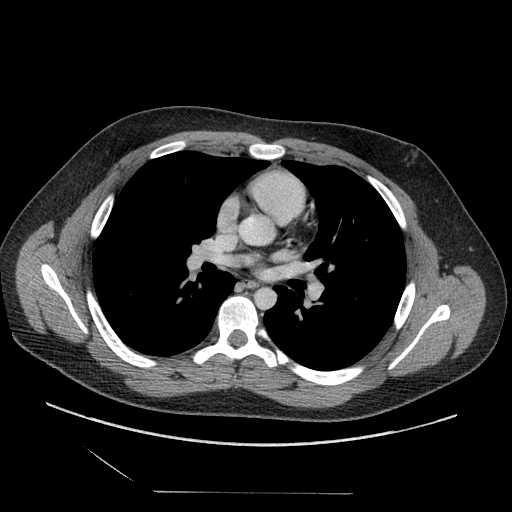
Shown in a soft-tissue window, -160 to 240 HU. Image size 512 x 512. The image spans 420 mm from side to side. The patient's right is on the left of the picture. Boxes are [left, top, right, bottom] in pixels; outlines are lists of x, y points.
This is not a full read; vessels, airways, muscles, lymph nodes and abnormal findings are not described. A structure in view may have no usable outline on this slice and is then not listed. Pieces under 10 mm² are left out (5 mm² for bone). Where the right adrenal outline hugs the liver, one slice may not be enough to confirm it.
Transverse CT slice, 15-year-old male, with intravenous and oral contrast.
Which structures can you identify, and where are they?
| Label | Position |
|---|---|
| Spinal canal | [227, 330, 247, 346] |
| Right lung | outline 184,151 219,158 262,160 267,164 238,183 223,199 217,210 213,232 192,243 185,259 187,275 180,281 179,290 197,280 204,263 212,264 216,271 228,272 235,281 231,292 219,304 207,334 192,347 178,353 153,355 125,343 108,320 94,286 94,252 116,200 129,180 147,162 with a hole 199,280 202,283 200,290 197,288 with a hole 181,295 184,298 176,304 175,301 |
| Left lung | outline 286,160 350,170 381,197 401,233 405,281 393,318 381,338 362,357 344,367 314,369 299,363 274,342 264,323 266,311 278,301 277,286 296,292 289,284 291,280 304,283 302,296 297,298 306,310 322,306 324,303 320,297 326,286 316,271 325,262 327,274 336,268 323,255 309,260 305,257 316,239 320,216 314,194 284,166 with a hole 340,218 342,224 338,236 330,247 with a hole 298,307 304,316 299,323 293,313 |
| Heart | outline 271,166 284,168 306,187 315,207 315,225 307,247 298,257 272,269 249,272 229,265 222,258 214,241 215,221 220,206 234,189 |
| Esophagus | [242, 279, 258, 287] |
| Bones | outline 44,264 49,266 55,273 61,288 69,298 76,315 85,327 85,331 79,326 74,319 68,305 61,295 46,283 41,269 42,265; outline 89,293 96,301 105,320 124,346 134,354 150,360 154,363 153,365 146,367 130,363 120,357 107,344 96,326 89,309; outline 107,192 113,194 113,200 109,213 99,233 97,235 93,235 91,231 92,223 104,202; outline 173,142 183,142 183,145 175,151 164,153 156,157 151,156 151,154 156,149 164,144 170,144; outline 237,296 249,300 255,309 257,323 253,336 257,344 261,348 269,350 276,359 278,358 279,351 287,358 287,361 280,363 276,359 276,364 271,367 262,357 254,353 241,358 231,358 221,352 209,356 201,363 194,360 198,352 218,342 220,337 220,328 218,325 220,309 227,300 with a hole 236,328 245,332 248,341 245,345 235,350 227,344 226,338; [250, 144, 282, 158]; [260, 330, 265, 336]; outline 297,366 301,366 318,372 332,372 355,368 359,368 361,370 355,376 344,382 333,385 326,385 316,383 302,377 294,371 294,368; outline 369,177 382,184 395,198 403,214 405,221 405,224 403,226 399,223 389,205 370,181; outline 441,305 446,305 449,308 449,316 444,320 432,322 423,331 412,348 394,366 390,367 390,365 396,358 415,339 422,327; outline 410,284 412,284 414,287 413,302 406,318 398,327 395,321 396,312 402,296 |
| Skin surface | outline 166,106 204,106 261,118 346,124 385,134 422,150 450,183 491,247 503,274 507,302 497,338 485,360 439,391 376,417 347,423 295,423 172,415 137,409 81,387 26,351 14,337 1,291 1,239 33,196 94,135 121,118 |